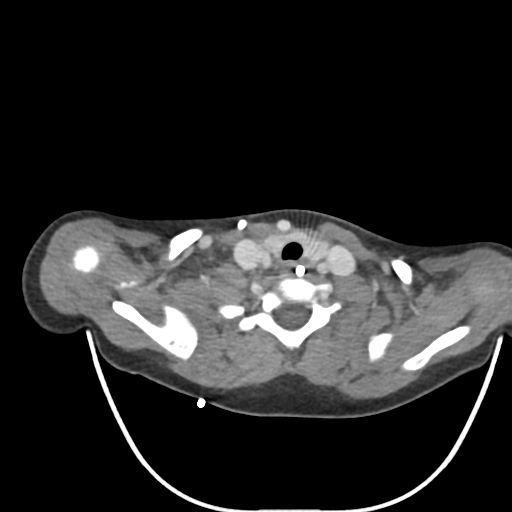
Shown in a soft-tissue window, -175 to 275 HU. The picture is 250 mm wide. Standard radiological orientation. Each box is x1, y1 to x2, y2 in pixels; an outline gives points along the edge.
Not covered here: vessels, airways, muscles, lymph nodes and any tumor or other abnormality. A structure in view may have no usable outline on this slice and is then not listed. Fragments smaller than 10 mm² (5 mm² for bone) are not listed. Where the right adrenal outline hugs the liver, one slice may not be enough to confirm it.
CT, axial slice, 3-year-old male, contrast given.
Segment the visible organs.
[{"structure": "spinal canal", "location": ["x1=279 y1=304 x2=305 y2=328"]},
{"structure": "esophagus", "location": ["x1=282 y1=262 x2=311 y2=276"]},
{"structure": "bones", "location": ["x1=74 y1=247 x2=97 y2=271", "outline [115, 302, 128, 304, 143, 318, 158, 327, 163, 326, 166, 322, 165, 309, 167, 307, 179, 311, 187, 319, 196, 333, 197, 340, 193, 350, 185, 358, 172, 353, 136, 324, 117, 313, 113, 308]", "outline [189, 230, 198, 230, 200, 232, 199, 237, 175, 257, 170, 258, 169, 253, 170, 244, 172, 240, 179, 234]", "x1=221 y1=306 x2=242 y2=317", "outline [286, 279, 303, 280, 315, 286, 325, 284, 328, 286, 327, 289, 318, 289, 314, 292, 314, 301, 324, 307, 333, 304, 338, 305, 338, 308, 329, 316, 324, 325, 311, 332, 296, 346, 286, 345, 271, 332, 258, 325, 249, 329, 243, 329, 240, 326, 243, 319, 259, 314, 264, 310, 262, 299, 268, 293, 274, 294, 280, 301, 269, 312, 269, 315, 277, 325, 285, 330, 295, 331, 307, 323, 312, 315, 312, 303, 308, 300, 288, 298, 280, 288, 280, 284]", "x1=369 y1=334 x2=390 y2=359", "x1=393 y1=260 x2=411 y2=283", "outline [463, 326, 468, 329, 464, 336, 454, 343, 434, 353, 423, 365, 416, 369, 408, 369, 404, 366, 407, 360, 424, 350, 437, 338, 451, 330]"]},
{"structure": "skin surface", "location": ["outline [80, 210, 131, 218, 214, 218, 270, 210, 310, 210, 411, 244, 505, 244, 511, 249, 510, 331, 504, 330, 495, 337, 489, 358, 481, 366, 408, 403, 380, 413, 335, 419, 268, 417, 214, 407, 204, 397, 189, 397, 138, 375, 120, 371, 96, 349, 94, 338, 87, 329, 55, 333, 39, 324, 30, 314, 22, 292, 26, 257, 49, 224]"]}]